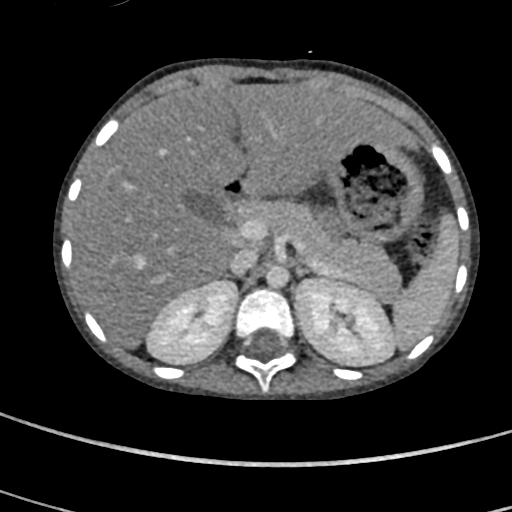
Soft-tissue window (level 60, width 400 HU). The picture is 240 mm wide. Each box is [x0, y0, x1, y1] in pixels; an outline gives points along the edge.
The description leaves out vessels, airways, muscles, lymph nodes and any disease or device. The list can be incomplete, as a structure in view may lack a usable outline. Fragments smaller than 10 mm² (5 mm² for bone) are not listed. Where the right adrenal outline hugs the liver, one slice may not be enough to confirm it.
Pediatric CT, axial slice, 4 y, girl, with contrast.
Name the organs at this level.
Liver, right kidney, gallbladder, duodenum, pancreas, spinal canal, left kidney, small intestine, stomach, spleen and large intestine.
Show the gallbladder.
At [177, 184, 232, 225].
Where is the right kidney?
Outline 215,281 229,281 237,288 233,322 219,346 206,357 184,365 165,363 154,357 146,347 146,335 157,313 178,294.
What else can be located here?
- Liver: outline 242,84 299,84 351,96 399,121 417,137 421,148 403,147 357,133 332,150 314,183 294,194 251,196 245,193 244,184 237,177 225,181 218,192 185,182 175,196 179,209 199,222 227,229 225,268 221,274 183,289 168,299 153,316 141,340 133,347 124,347 96,318 74,271 75,226 88,171 123,122 146,104 181,88
- Duodenum: [222, 178, 242, 197]
- Pancreas: outline 244,199 298,202 329,235 382,246 401,276 403,290 391,303 383,303 376,293 352,281 334,264 312,254 291,232 267,221 239,219 236,203
- Spinal canal: [250, 329, 279, 359]
- Left kidney: outline 308,278 337,280 373,294 391,325 394,353 378,363 345,366 318,352 305,338 294,306 296,289
- Small intestine: [314, 203, 345, 236]
- Stomach: outline 358,135 399,150 413,161 421,176 423,207 411,227 396,239 367,241 353,236 344,224 326,179 326,164 331,155 343,142
- Spleen: outline 446,215 455,220 458,232 457,260 451,289 433,327 420,341 402,352 396,343 393,305 416,275 434,257 440,221
- Large intestine: [408, 214, 437, 264]
- Bones: [62, 240, 71, 265]; [69, 180, 80, 200]; [86, 314, 105, 340]; [96, 120, 117, 145]; [155, 367, 182, 378]; outline 286,354 292,355 294,358 293,363 287,367 278,369 270,377 268,388 266,390 263,389 259,379 253,373 241,368 236,363 239,356 243,356 247,359 256,360 262,364 266,364 271,360 280,358; [237, 290, 292, 335]; [334, 369, 361, 379]; [409, 336, 432, 358]; [432, 146, 450, 173]; [456, 266, 466, 291]; [457, 208, 468, 229]
- Skin surface: outline 203,58 306,58 347,64 379,76 402,90 440,129 471,190 479,227 479,260 471,297 458,327 417,370 378,389 338,399 222,399 165,391 143,383 109,364 83,338 62,297 53,258 54,215 66,172 96,123 132,85 161,67